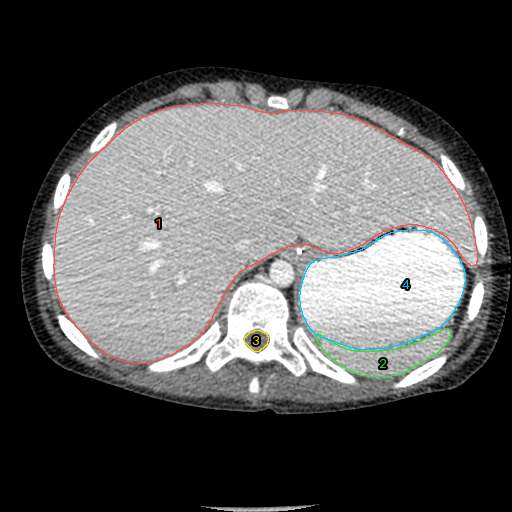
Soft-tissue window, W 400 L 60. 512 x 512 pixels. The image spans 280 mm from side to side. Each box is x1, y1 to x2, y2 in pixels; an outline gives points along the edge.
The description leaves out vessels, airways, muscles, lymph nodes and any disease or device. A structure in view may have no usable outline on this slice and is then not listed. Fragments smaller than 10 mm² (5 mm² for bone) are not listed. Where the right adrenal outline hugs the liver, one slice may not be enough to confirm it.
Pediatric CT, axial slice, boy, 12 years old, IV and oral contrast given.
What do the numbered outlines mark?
1: liver
2: spleen
3: spinal canal
4: stomach
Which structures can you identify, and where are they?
Liver at outline [200, 103, 239, 105, 263, 112, 309, 110, 345, 114, 411, 146, 434, 161, 459, 194, 475, 238, 476, 264, 467, 263, 442, 234, 416, 224, 393, 227, 362, 245, 340, 253, 295, 244, 242, 270, 230, 284, 204, 331, 182, 349, 145, 363, 122, 361, 107, 355, 74, 325, 56, 292, 53, 264, 60, 211, 86, 164, 125, 127, 164, 108]. Spinal canal at x1=244 y1=330 x2=268 y2=351. Esophagus: x1=294 y1=246 x2=304 y2=256. Stomach at outline [407, 229, 437, 234, 451, 247, 463, 266, 463, 292, 449, 318, 433, 331, 385, 348, 356, 349, 315, 334, 302, 315, 299, 301, 302, 279, 309, 264, 320, 258, 359, 250, 385, 234]. The spleen is at outline [443, 329, 449, 329, 450, 336, 446, 344, 437, 353, 410, 369, 391, 376, 360, 375, 350, 371, 327, 355, 315, 338, 318, 333, 351, 350, 377, 351, 404, 347]. Bones: x1=42 y1=244 x2=53 y2=278; x1=54 y1=174 x2=70 y2=208; outline [58, 316, 63, 316, 69, 320, 81, 333, 89, 346, 96, 354, 95, 357, 78, 347, 64, 333, 60, 326]; outline [113, 123, 115, 124, 115, 129, 112, 136, 98, 150, 93, 152, 90, 151, 91, 145, 98, 135, 105, 128]; outline [247, 282, 266, 284, 277, 290, 286, 301, 287, 341, 303, 359, 305, 370, 301, 374, 296, 375, 277, 359, 255, 361, 240, 356, 233, 357, 212, 371, 206, 363, 210, 347, 198, 360, 187, 365, 167, 371, 156, 371, 150, 367, 190, 346, 216, 322, 220, 335, 215, 343, 221, 343, 228, 332, 230, 302, 236, 290] with a hole [256, 327, 270, 337, 268, 345, 259, 353, 252, 351, 243, 341, 244, 335]; x1=250 y1=379 x2=258 y2=392; x1=268 y1=96 x2=288 y2=108; outline [298, 328, 301, 328, 303, 330, 309, 340, 325, 357, 332, 363, 339, 366, 347, 372, 353, 378, 353, 381, 350, 383, 342, 382, 323, 373, 315, 371, 294, 341, 294, 334]; outline [442, 356, 444, 357, 444, 362, 432, 374, 415, 383, 412, 383, 404, 387, 396, 386, 414, 370]; outline [442, 156, 445, 156, 454, 165, 460, 174, 464, 183, 463, 188, 461, 189, 456, 187, 443, 170, 441, 157]; outline [479, 283, 482, 285, 484, 291, 482, 301, 478, 309, 478, 312, 472, 319, 470, 319, 468, 313, 468, 306, 474, 288]; x1=474 y1=217 x2=487 y2=254. Skin surface: outline [199, 66, 241, 68, 291, 78, 387, 88, 427, 106, 465, 139, 491, 181, 510, 229, 511, 247, 510, 299, 493, 349, 472, 376, 451, 389, 359, 409, 301, 414, 228, 411, 182, 405, 134, 393, 69, 371, 44, 352, 28, 322, 20, 268, 26, 224, 47, 171, 74, 131, 113, 96, 152, 76].